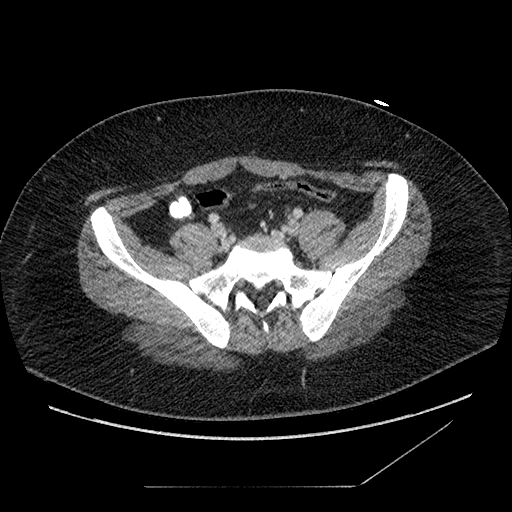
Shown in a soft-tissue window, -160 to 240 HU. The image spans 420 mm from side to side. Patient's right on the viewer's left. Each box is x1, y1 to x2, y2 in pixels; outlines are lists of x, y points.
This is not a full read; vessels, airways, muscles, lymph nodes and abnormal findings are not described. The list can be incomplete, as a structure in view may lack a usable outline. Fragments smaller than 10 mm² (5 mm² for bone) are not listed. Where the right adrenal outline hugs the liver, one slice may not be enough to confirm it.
Axial CT, 16 y, male, with intravenous and oral contrast.
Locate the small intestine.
Outline [180, 196, 184, 196, 187, 198, 190, 205, 190, 211, 184, 216, 171, 215, 169, 206, 173, 200]; about 2.4 cm² on this slice.
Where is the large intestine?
Outline [211, 187, 223, 188, 227, 190, 230, 195, 227, 199, 226, 204, 222, 208, 212, 210, 201, 210, 194, 202, 192, 196, 197, 192]; outline [290, 178, 301, 178, 320, 188, 332, 190, 335, 193, 329, 201, 322, 201, 296, 190, 272, 190, 258, 194, 255, 194, 251, 191, 254, 187, 260, 184]; about 11.2 cm² on this slice.
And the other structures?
Skeleton: outline [391, 174, 402, 177, 407, 185, 407, 204, 401, 226, 355, 281, 331, 323, 316, 340, 312, 340, 302, 328, 300, 317, 307, 301, 295, 306, 291, 294, 277, 278, 258, 286, 241, 277, 229, 291, 224, 307, 203, 293, 197, 294, 228, 325, 226, 344, 222, 347, 213, 344, 179, 307, 104, 253, 91, 221, 97, 209, 104, 209, 126, 251, 145, 272, 160, 280, 172, 280, 186, 286, 192, 279, 222, 266, 236, 246, 260, 253, 285, 248, 296, 267, 333, 273, 361, 259, 377, 241, 384, 222, 386, 184]; outline [239, 294, 244, 295, 248, 299, 252, 304, 253, 309, 248, 309, 246, 307, 238, 306, 236, 304, 236, 297]; x1=269 y1=293 x2=285 y2=308
Outer skin contour: outline [270, 88, 324, 92, 379, 106, 446, 142, 496, 192, 509, 215, 511, 272, 509, 295, 493, 344, 480, 354, 422, 383, 367, 405, 323, 415, 247, 423, 194, 423, 131, 413, 67, 391, 32, 373, 12, 332, 2, 295, 0, 272, 1, 231, 32, 175, 75, 136, 119, 112, 177, 98]